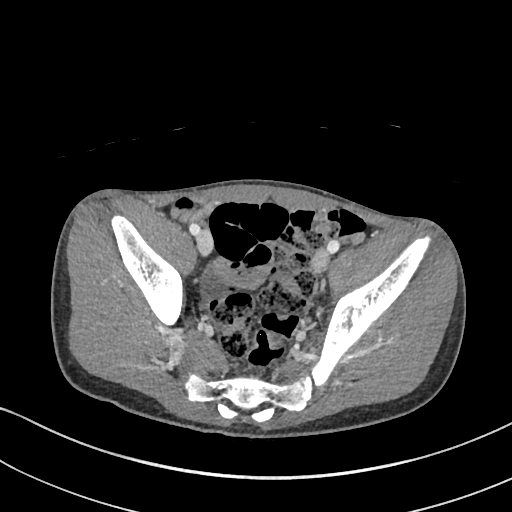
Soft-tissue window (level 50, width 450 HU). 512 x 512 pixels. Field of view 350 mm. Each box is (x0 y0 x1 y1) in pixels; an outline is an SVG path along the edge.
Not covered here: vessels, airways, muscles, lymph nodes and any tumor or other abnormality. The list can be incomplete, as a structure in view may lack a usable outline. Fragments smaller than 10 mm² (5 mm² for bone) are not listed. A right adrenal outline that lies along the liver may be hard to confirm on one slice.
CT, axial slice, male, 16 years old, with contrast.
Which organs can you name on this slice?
Small intestine, large intestine and urinary bladder.
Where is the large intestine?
Outline M338 207L347 208L364 219L366 235L354 244L332 238L314 253L310 263L315 279L313 296L283 356L261 369H251L243 361L229 359L218 343L204 305L222 295L228 287L254 291L265 283L275 263V244L288 225L292 210Z.
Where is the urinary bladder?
Outline M209 263L211 264L214 271L224 284L225 289L221 293L213 297L203 299L199 293V285L202 272Z.
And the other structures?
Small intestine: outline M182 195L195 196L210 204L272 201L288 210L287 224L272 248L273 262L259 286L244 289L224 281L212 263L215 250L208 227L194 221L180 223L170 214L173 202Z
Bones: outline M115 216L125 218L144 241L179 274L182 282V301L179 315L172 324H165L157 317L124 265L112 227V219Z; outline M192 375L208 382L250 378L280 387H289L297 382L302 387L304 385L303 380L309 377L311 392L305 406L300 410H289L265 400L252 407L237 405L229 398L225 400L217 397L205 401H192L188 398L189 392L186 387V383Z; (218 404 236 418); (252 408 273 421); outline M426 237L429 239L427 247L405 287L342 354L326 380L316 385L312 370L321 357L328 326L338 301L381 274L414 241Z
Skin surface: outline M228 180H277L310 186L358 206L394 216L429 220L446 233L463 272L465 322L451 372L427 402L402 417L357 431L298 439L256 440L210 432L196 433L157 423L86 395L66 379L54 349L50 294L58 241L75 206L90 194L110 188L184 190Z